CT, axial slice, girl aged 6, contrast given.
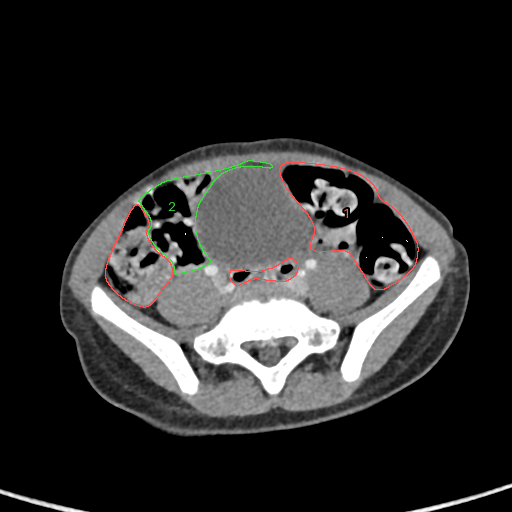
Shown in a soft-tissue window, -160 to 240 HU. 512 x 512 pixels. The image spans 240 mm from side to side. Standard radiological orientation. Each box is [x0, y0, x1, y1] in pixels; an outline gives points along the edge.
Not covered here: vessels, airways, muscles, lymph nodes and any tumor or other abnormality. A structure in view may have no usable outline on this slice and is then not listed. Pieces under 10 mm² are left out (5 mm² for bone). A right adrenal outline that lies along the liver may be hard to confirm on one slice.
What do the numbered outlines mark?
1: large bowel
2: small bowel
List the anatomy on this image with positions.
Small bowel: outline 247,160 270,163 272,167 236,167 222,173 212,183 200,201 195,217 197,238 211,262 195,270 175,274 172,262 151,241 148,234 151,221 138,200 166,180 219,170. Large bowel at outline 136,204 147,216 149,226 146,234 149,241 170,262 173,272 156,299 145,307 122,298 105,278 105,268 112,248 130,210; outline 288,258 293,258 296,261 298,269 296,274 286,281 275,281 255,278 239,285 235,285 229,278 229,272 231,269 260,271 271,268; outline 286,162 336,166 369,180 379,197 391,205 409,226 418,247 413,268 388,287 374,289 348,252 311,249 313,224 280,176 279,168. The bladder is at outline 245,168 275,172 305,220 305,233 298,249 281,261 258,269 219,264 204,248 198,232 200,206 211,188 225,174. The bone is at outline 96,287 133,320 173,340 178,345 198,381 197,389 194,393 190,394 182,391 169,368 144,343 93,310 91,297; outline 283,298 298,302 318,317 335,322 339,330 331,347 309,353 290,370 278,392 270,393 244,365 230,361 214,363 205,359 194,347 195,339 212,330 233,307 253,300 264,304 with a hole 285,335 295,336 298,343 271,367 263,366 239,346 244,341 265,341; outline 428,257 431,257 437,263 439,269 438,279 381,330 363,359 359,375 356,379 347,381 343,377 341,367 355,329 361,322 386,307 399,296 410,284. The body surface (skin) is at outline 268,138 300,138 333,148 401,182 437,208 450,224 468,261 469,296 463,320 448,349 428,372 365,411 306,427 264,433 183,437 158,431 107,401 86,378 60,312 60,286 67,258 84,230 109,204 169,160 208,144.